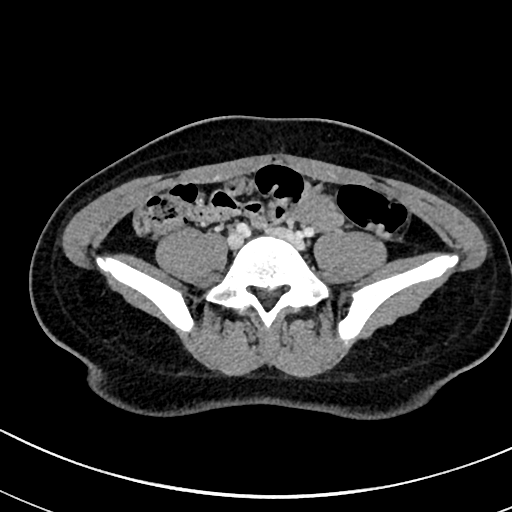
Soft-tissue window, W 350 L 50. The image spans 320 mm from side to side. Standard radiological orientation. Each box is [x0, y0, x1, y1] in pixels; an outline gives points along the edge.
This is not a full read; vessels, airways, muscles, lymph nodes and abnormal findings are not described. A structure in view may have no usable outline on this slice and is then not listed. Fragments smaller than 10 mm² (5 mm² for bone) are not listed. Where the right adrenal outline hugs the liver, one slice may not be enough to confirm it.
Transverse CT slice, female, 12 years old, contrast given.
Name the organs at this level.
Small intestine and large intestine.
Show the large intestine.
Outline 184,181 194,182 200,191 199,198 190,212 191,222 164,233 152,241 137,235 131,220 131,214 135,208 157,192; outline 341,184 368,186 403,203 408,209 406,222 389,240 354,225 339,211 335,202 336,191.
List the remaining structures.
- Small intestine: outline 273,162 297,170 314,186 323,184 324,192 331,195 344,219 342,226 319,232 301,221 287,219 258,229 244,215 210,224 193,222 193,208 207,204 214,189 223,189 225,181
- Bones: outline 98,258 104,261 107,258 117,260 178,292 192,320 191,327 188,330 183,330 176,326 147,296 121,282 108,270 100,267 97,262; outline 260,237 273,237 290,244 327,289 327,295 312,305 287,305 281,308 268,326 251,304 236,308 206,298 223,281 239,251 247,243 with a hole 282,284 289,284 290,290 267,313 245,289 247,285 268,285 271,288; outline 439,256 456,256 457,261 452,266 447,267 437,277 413,283 390,295 370,314 361,329 353,337 343,339 340,336 339,324 350,310 354,293 380,280 416,268
- Skin surface: outline 226,115 323,118 351,124 389,140 465,191 491,219 510,250 510,330 493,351 420,406 383,419 352,419 273,405 235,406 156,417 127,411 100,396 78,360 45,333 34,314 28,277 40,234 59,204 98,171 176,128